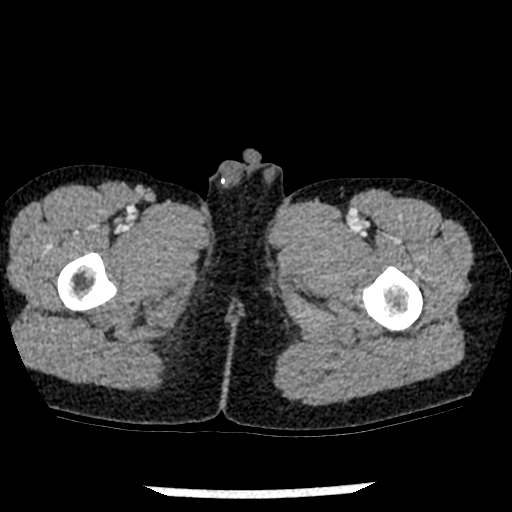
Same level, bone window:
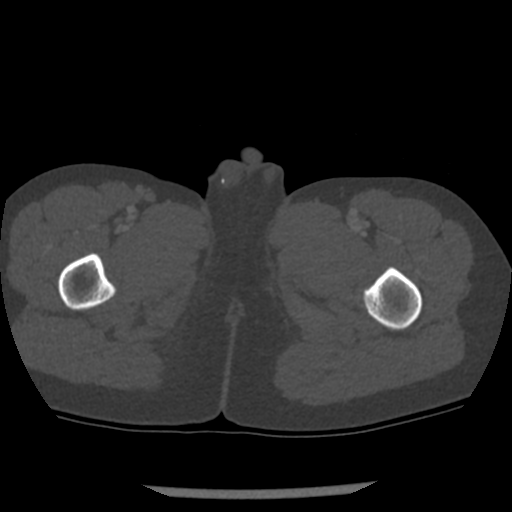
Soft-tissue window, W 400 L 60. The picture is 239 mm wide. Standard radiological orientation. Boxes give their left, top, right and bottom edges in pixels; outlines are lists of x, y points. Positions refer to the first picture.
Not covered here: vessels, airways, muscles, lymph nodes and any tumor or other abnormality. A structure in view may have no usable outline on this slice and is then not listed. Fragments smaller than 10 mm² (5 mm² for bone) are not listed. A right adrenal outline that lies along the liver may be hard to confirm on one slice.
Transverse CT slice, male, 7 years old, with intravenous contrast.
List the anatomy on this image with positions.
Gonads (testes) at left=221, top=163, right=242, bottom=188; left=262, top=166, right=277, bottom=183. Left proximal femur: outline (389, 268) (393, 268) (404, 275) (416, 287) (421, 296) (422, 304) (418, 315) (410, 324) (402, 328) (390, 328) (379, 322) (369, 314) (364, 302) (364, 291) (369, 289). Other bones: left=57, top=252, right=116, bottom=310. Skin surface at outline (249, 153) (270, 162) (292, 186) (337, 178) (410, 178) (444, 188) (478, 216) (510, 259) (510, 301) (487, 362) (464, 396) (445, 405) (368, 425) (315, 431) (261, 429) (222, 419) (185, 425) (117, 423) (62, 411) (44, 397) (20, 354) (1, 302) (1, 211) (12, 195) (46, 172) (81, 164) (129, 168) (195, 189) (203, 186) (220, 166).